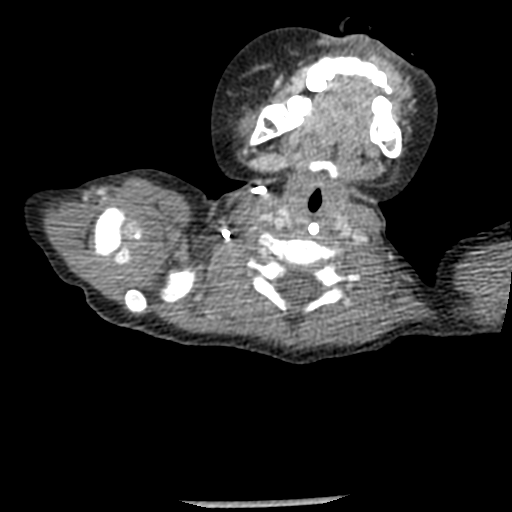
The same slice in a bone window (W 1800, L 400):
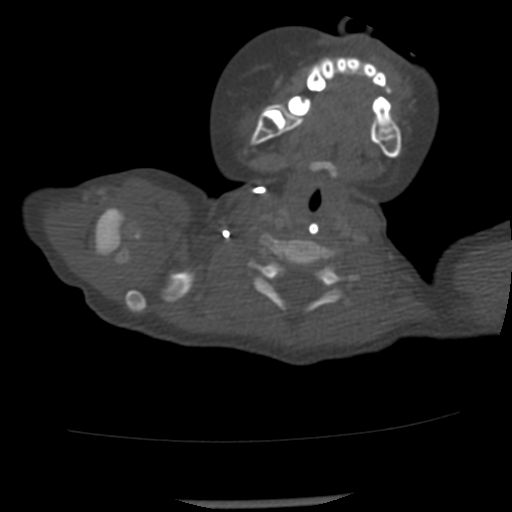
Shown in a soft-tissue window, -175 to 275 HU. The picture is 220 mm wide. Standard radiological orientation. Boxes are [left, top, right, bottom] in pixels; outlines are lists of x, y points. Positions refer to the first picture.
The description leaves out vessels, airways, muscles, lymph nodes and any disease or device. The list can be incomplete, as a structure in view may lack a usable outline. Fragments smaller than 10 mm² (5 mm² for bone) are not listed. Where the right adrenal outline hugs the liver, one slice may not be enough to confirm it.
Axial CT image, 2-year-old male, with intravenous and oral contrast.
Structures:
- Spinal canal: outline 291,271 308,272 314,275 320,283 320,288 317,294 311,300 302,305 294,305 288,302 280,293 277,286 277,277 280,274
- Esophagus: [302, 218, 325, 238]
- Bones: outline 108,208 116,208 122,212 124,219 119,227 119,245 107,255 103,255 96,252 95,228 99,217; [115, 248, 129, 263]; [125, 290, 146, 311]; [126, 226, 141, 239]; outline 185,270 193,273 194,278 191,287 183,296 174,301 167,301 163,297 163,291 168,286 170,274 182,272; outline 250,260 253,260 257,264 262,266 273,261 284,269 281,274 278,274 272,279 267,278 265,276 262,277 273,287 274,290 283,300 285,309 280,308 268,297 259,292 254,287 254,278 260,276 261,272 255,267 251,267 248,265 248,262; outline 293,95 309,98 313,108 311,111 312,116 308,117 304,123 293,129 285,131 260,143 251,144 250,139 262,110 273,103 283,103; outline 265,233 278,240 311,240 321,246 324,246 331,250 335,250 335,253 325,259 321,257 307,264 290,262 285,258 279,258 267,246 260,242 261,236; outline 340,56 356,57 361,61 374,64 379,70 387,74 387,83 392,91 387,93 383,88 375,86 365,76 354,74 345,76 340,73 336,74 331,80 332,83 337,84 336,86 331,86 321,92 309,90 305,84 305,78 302,77 304,69 310,67 324,57 335,58; [306, 288, 341, 310]; [309, 161, 337, 177]; [315, 266, 343, 286]; [348, 275, 357, 280]; outline 379,95 385,97 392,104 391,113 394,116 395,123 400,131 401,149 399,154 395,157 388,157 380,147 369,138 369,127 374,115 371,110 371,102 376,96
- Skin surface: outline 287,27 367,35 414,64 428,77 437,99 435,130 417,171 387,206 387,231 405,258 426,272 460,240 493,228 510,228 511,282 507,300 510,304 494,328 468,336 407,337 372,351 308,363 283,361 230,347 182,344 122,327 102,317 55,271 35,243 26,226 25,209 35,194 45,190 139,169 165,172 208,192 220,190 224,177 213,152 210,129 212,103 219,80 230,61 249,42 266,32